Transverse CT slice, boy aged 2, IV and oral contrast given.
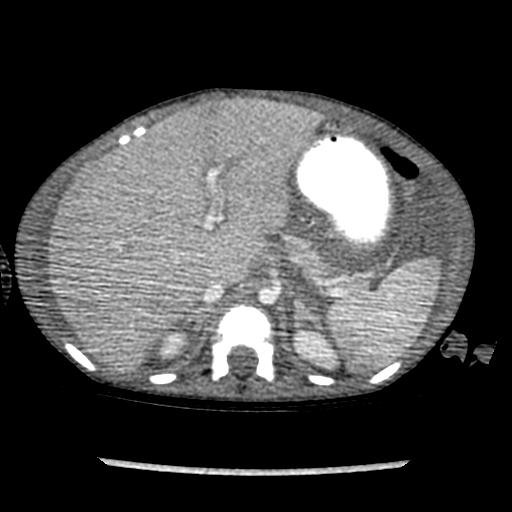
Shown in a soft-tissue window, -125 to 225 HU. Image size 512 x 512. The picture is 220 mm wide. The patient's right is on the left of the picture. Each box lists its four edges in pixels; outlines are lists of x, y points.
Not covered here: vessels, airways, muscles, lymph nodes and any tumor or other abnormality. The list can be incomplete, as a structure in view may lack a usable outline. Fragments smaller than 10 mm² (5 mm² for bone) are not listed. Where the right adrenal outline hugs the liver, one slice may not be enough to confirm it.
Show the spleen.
Outline (424, 256) (438, 257) (440, 279) (433, 307) (419, 335) (387, 365) (366, 376) (353, 375) (344, 364) (328, 330) (326, 312) (329, 305) (344, 296) (374, 292) (394, 267).
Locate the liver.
Outline (226, 97) (261, 98) (317, 110) (322, 114) (322, 122) (291, 165) (287, 218) (277, 233) (267, 237) (266, 254) (239, 284) (209, 285) (195, 308) (155, 340) (143, 372) (129, 377) (118, 376) (102, 367) (85, 350) (66, 323) (53, 296) (46, 267) (46, 242) (54, 214) (71, 178) (84, 162) (132, 140) (186, 108).
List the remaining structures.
Spinal canal: left=226, top=346, right=258, bottom=377
Stomach: outline (326, 131) (340, 131) (367, 140) (395, 181) (397, 212) (393, 227) (379, 250) (368, 257) (358, 258) (350, 254) (329, 230) (324, 215) (296, 191) (293, 179) (296, 160) (311, 140)
Pancreas: outline (284, 233) (293, 234) (308, 240) (315, 247) (326, 263) (331, 266) (350, 271) (343, 275) (334, 277) (303, 276) (300, 268) (288, 260) (282, 247) (281, 236); left=335, top=278, right=370, bottom=293
Large intestine: outline (382, 143) (389, 145) (402, 154) (413, 159) (421, 167) (421, 175) (413, 197) (409, 203) (404, 198) (400, 184) (394, 171) (378, 149) (379, 145)
Right adrenal gland: left=178, top=305, right=206, bottom=338
Left adrenal gland: outline (295, 293) (311, 310) (319, 316) (323, 325) (323, 331) (317, 330) (308, 322) (305, 322) (302, 325) (293, 328)
Right kidney: left=156, top=330, right=189, bottom=363
Left kidney: left=293, top=328, right=339, bottom=371
Bones: left=66, top=344, right=94, bottom=369; left=150, top=374, right=175, bottom=383; outline (241, 305) (258, 310) (265, 316) (269, 324) (270, 332) (263, 340) (272, 347) (271, 365) (273, 376) (270, 380) (256, 372) (259, 361) (257, 352) (243, 343) (233, 345) (226, 354) (227, 372) (216, 379) (213, 378) (213, 346) (222, 339) (222, 334) (218, 332) (219, 325) (232, 308); left=309, top=375, right=332, bottom=384; left=371, top=363, right=399, bottom=383
Skin surface: outline (208, 88) (297, 90) (353, 104) (406, 132) (428, 150) (461, 187) (475, 230) (475, 251) (467, 288) (447, 329) (421, 361) (391, 386) (379, 391) (324, 399) (224, 400) (143, 393) (90, 378) (59, 353) (32, 320) (18, 286) (14, 237) (24, 209) (38, 187) (73, 152) (121, 120) (164, 100)